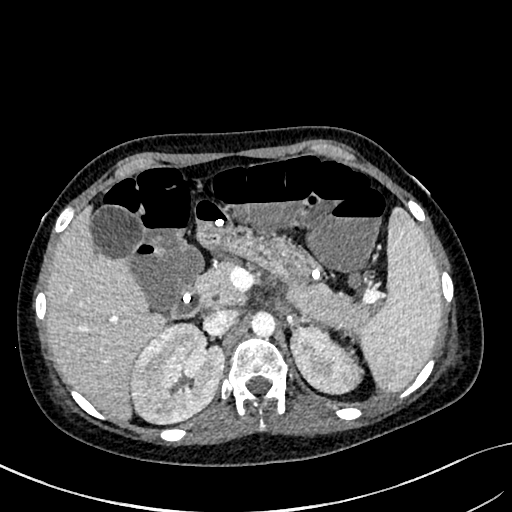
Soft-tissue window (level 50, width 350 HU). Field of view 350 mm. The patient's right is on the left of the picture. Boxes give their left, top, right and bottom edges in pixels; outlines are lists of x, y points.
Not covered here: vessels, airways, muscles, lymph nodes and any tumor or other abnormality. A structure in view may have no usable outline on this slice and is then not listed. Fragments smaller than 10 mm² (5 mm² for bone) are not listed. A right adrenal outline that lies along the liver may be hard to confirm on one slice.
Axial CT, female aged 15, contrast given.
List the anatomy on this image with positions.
Liver at outline (88, 205) (91, 210) (87, 234) (94, 249) (103, 258) (126, 265) (142, 291) (148, 309) (166, 321) (133, 362) (129, 377) (131, 415) (124, 419) (117, 419) (97, 407) (69, 382) (58, 367) (48, 340) (46, 310) (52, 258) (68, 226). Gallbladder: left=89, top=205, right=144, bottom=260. The large bowel is at outline (156, 166) (178, 166) (187, 178) (192, 200) (184, 235) (187, 243) (198, 249) (205, 263) (193, 284) (179, 291) (169, 309) (169, 321) (161, 313) (150, 310) (145, 294) (127, 264) (146, 236) (142, 221) (125, 206) (101, 201) (103, 193) (117, 181); outline (305, 153) (338, 160) (364, 172) (385, 196) (387, 207) (375, 246) (367, 265) (361, 270) (344, 272) (322, 264) (307, 248) (306, 230) (301, 226) (263, 231) (240, 223) (212, 194) (210, 178) (216, 172). Right kidney at outline (181, 323) (193, 324) (203, 335) (207, 346) (217, 345) (222, 350) (222, 374) (211, 401) (203, 409) (176, 423) (152, 423) (138, 414) (132, 402) (132, 370) (139, 355) (156, 335). Duodenum: left=170, top=286, right=203, bottom=319. Small bowel: outline (202, 198) (216, 203) (245, 228) (291, 238) (324, 269) (324, 277) (306, 285) (288, 285) (274, 278) (259, 265) (234, 253) (201, 245) (196, 238) (194, 207) (196, 201). Pancreas: left=195, top=261, right=247, bottom=308; outline (319, 283) (327, 285) (335, 293) (343, 293) (368, 306) (370, 316) (360, 328) (357, 336) (331, 327) (300, 312) (285, 298) (285, 293) (290, 288). Vertebral canal at left=246, top=376, right=272, bottom=394. The left kidney is at outline (305, 326) (318, 328) (330, 335) (358, 364) (362, 375) (359, 383) (353, 389) (345, 393) (329, 394) (316, 389) (306, 380) (290, 353) (291, 337). The spleen is at outline (397, 206) (419, 226) (431, 247) (441, 279) (442, 307) (437, 335) (422, 370) (403, 390) (389, 392) (376, 384) (359, 335) (386, 299) (388, 221). Bone: left=35, top=293, right=46, bottom=318; outline (66, 209) (69, 209) (72, 212) (72, 217) (65, 228) (61, 231) (56, 231) (56, 222) (60, 215); outline (74, 391) (87, 400) (95, 410) (103, 417) (96, 417) (83, 409) (74, 399) (72, 395) (72, 392); left=161, top=429, right=185, bottom=441; outline (254, 338) (265, 340) (273, 345) (286, 365) (284, 409) (281, 413) (278, 411) (278, 399) (266, 396) (272, 386) (272, 381) (263, 375) (252, 375) (245, 382) (246, 388) (253, 397) (251, 399) (246, 398) (242, 402) (244, 411) (242, 414) (239, 413) (236, 406) (232, 388) (227, 388) (223, 393) (224, 396) (222, 396) (222, 384) (229, 376) (236, 349) (241, 343); left=336, top=408, right=360, bottom=419; outline (430, 361) (433, 363) (433, 366) (426, 379) (414, 390) (403, 396) (402, 394) (412, 385) (424, 367); left=408, top=201, right=424, bottom=220; left=442, top=273, right=453, bottom=300. The body surface (skin) is at outline (292, 126) (343, 128) (372, 140) (425, 187) (445, 214) (467, 257) (481, 308) (483, 354) (470, 388) (443, 409) (355, 447) (314, 459) (265, 465) (191, 467) (138, 461) (87, 445) (59, 429) (39, 407) (26, 380) (18, 347) (16, 310) (28, 250) (42, 218) (60, 193) (89, 162) (130, 140) (160, 134) (243, 132).